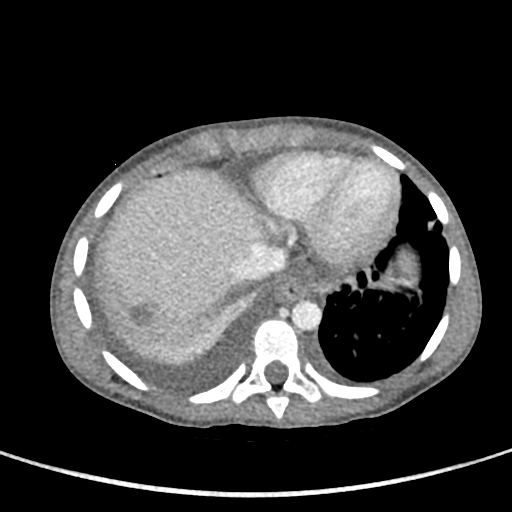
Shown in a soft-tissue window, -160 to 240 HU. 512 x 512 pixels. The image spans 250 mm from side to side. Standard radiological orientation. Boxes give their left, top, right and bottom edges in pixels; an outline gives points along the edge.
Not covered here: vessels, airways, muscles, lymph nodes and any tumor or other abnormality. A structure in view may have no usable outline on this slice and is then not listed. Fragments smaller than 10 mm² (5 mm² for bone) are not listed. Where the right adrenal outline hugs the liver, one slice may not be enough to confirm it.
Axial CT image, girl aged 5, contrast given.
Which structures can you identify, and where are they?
Liver: outline (188, 169) (210, 171) (229, 182) (255, 212) (264, 241) (253, 244) (246, 251) (237, 280) (214, 306) (193, 317) (172, 321) (156, 314) (151, 302) (129, 307) (118, 298) (104, 274) (101, 249) (117, 216) (138, 191) (164, 176); left=398, top=250, right=417, bottom=274. The heart is at outline (308, 149) (364, 154) (385, 163) (397, 176) (398, 205) (393, 229) (374, 258) (363, 267) (340, 272) (318, 263) (310, 253) (302, 226) (268, 212) (254, 193) (249, 174) (255, 164) (286, 152). The vertebral canal is at left=265, top=361, right=287, bottom=383. Esophagus: left=275, top=278, right=303, bottom=303. The left lung is at outline (403, 176) (427, 199) (433, 211) (434, 217) (425, 223) (425, 230) (435, 232) (439, 227) (439, 235) (447, 247) (447, 284) (441, 316) (412, 361) (386, 377) (359, 381) (347, 377) (332, 365) (320, 344) (318, 332) (329, 298) (342, 291) (346, 292) (346, 298) (356, 294) (362, 307) (365, 295) (370, 292) (377, 295) (377, 306) (386, 295) (392, 303) (395, 297) (402, 296) (407, 301) (406, 315) (410, 320) (424, 305) (422, 251) (407, 235) (399, 233) (400, 209) (405, 203). Bone at left=73, top=238, right=87, bottom=275; left=74, top=288, right=91, bottom=327; left=95, top=184, right=121, bottom=216; outline (105, 351) (111, 354) (133, 372) (143, 383) (146, 389) (136, 387) (118, 374) (106, 361) (103, 354) (103, 352); outline (242, 364) (245, 367) (244, 372) (233, 389) (226, 397) (207, 403) (196, 403) (190, 400) (191, 397) (210, 390) (224, 382); outline (270, 320) (285, 322) (293, 330) (297, 342) (296, 356) (299, 362) (299, 371) (317, 388) (320, 395) (315, 401) (308, 400) (300, 393) (284, 389) (283, 386) (288, 378) (289, 369) (279, 359) (273, 359) (264, 366) (263, 374) (270, 385) (267, 391) (251, 393) (239, 402) (233, 399) (236, 388) (252, 372) (257, 357) (254, 343) (256, 333) (263, 323); left=267, top=397, right=288, bottom=418; outline (307, 364) (309, 364) (319, 375) (336, 384) (351, 387) (368, 387) (373, 388) (377, 391) (372, 395) (361, 398) (343, 398) (338, 396) (332, 396) (328, 394) (317, 381) (306, 371); left=373, top=146, right=404, bottom=168; outline (445, 316) (447, 316) (448, 319) (447, 327) (439, 343) (425, 359) (421, 359) (428, 342) (439, 323); left=428, top=192, right=448, bottom=223; left=449, top=247, right=460, bottom=283. The body surface (skin) is at outline (273, 116) (323, 117) (369, 128) (408, 152) (440, 185) (469, 241) (481, 289) (480, 324) (465, 358) (441, 381) (388, 413) (341, 425) (307, 429) (235, 425) (183, 427) (116, 403) (84, 385) (64, 363) (50, 320) (50, 287) (56, 257) (82, 204) (115, 168) (161, 138) (210, 123).